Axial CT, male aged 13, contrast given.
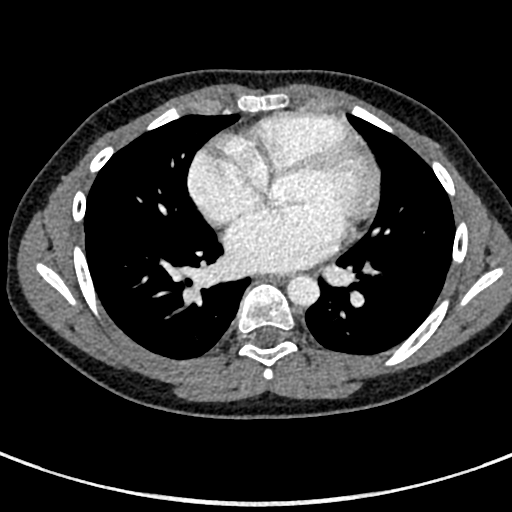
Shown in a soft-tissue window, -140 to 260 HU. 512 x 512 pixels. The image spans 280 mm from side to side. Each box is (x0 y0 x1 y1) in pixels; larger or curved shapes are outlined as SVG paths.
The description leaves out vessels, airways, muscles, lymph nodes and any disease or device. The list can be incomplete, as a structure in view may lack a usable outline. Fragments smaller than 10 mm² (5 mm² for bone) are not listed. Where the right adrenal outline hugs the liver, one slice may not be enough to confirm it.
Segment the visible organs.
Spinal canal: (255 325 280 347)
Right lung: outline M232 115L236 117L232 123L214 133L195 151L185 176L189 203L215 237L221 252L208 261L204 251L196 249L193 253L200 259L197 266L188 263L175 265L164 257L157 258V265L173 282L181 285V304L162 319L168 320L193 304L201 309L204 306L202 291L213 286L242 282L243 291L225 330L206 351L191 357H171L139 343L106 310L96 290L86 254L84 220L88 196L106 163L143 134L185 116Z with a hole M158 201L168 209L166 216L157 210Z with a hole M146 273L150 278L130 290L129 287Z with a hole M161 289H172L175 293L160 298L150 297Z; about 67.9 cm² on this slice
Left lung: outline M351 116L387 132L410 148L433 172L445 191L453 216L451 259L429 312L405 338L372 353H350L326 347L306 323V312L322 294V282L332 288H350L348 301L357 309L365 304L366 297L354 286L363 277L383 274L368 259L358 271L351 263H337L364 237L373 238L381 232L387 236L391 231L389 227L383 230L380 225H373L382 195V168L371 146L350 122Z; about 52.2 cm² on this slice
Heart: outline M286 110L337 114L349 123L377 166L380 182L377 205L366 230L334 259L297 272L245 271L227 257L219 236L189 192L188 176L196 155L214 135L251 116Z; about 72.9 cm² on this slice
Esophagus: (258 274 289 287)
Skeleton: outline M38 264H42L49 268L61 279L74 299V303H70L57 289L40 274L36 268Z; (72 192 85 220); outline M75 248H78L81 251L87 265V269L93 287L96 312L93 311L86 301L76 275V270L74 266Z; (90 147 112 171); (148 108 177 129); (238 92 288 111); (239 284 292 332); outline M283 342H291L295 345L296 349L278 358L269 366L248 355L240 354V350L247 344H250L260 349H269L274 348Z; (264 369 271 378); outline M356 106L362 108L381 120L389 126L391 130L388 131L354 114L352 111Z; outline M445 301L447 302V308L441 321L433 333L413 353L405 359L391 365L387 364V361L404 342Z; outline M435 162L440 164L446 170L451 178L454 188V192L452 194L446 190L436 175L433 168V164Z; (453 223 467 261); outline M497 268L501 269V274L493 282L480 290L463 305L461 302L462 299L474 284L485 274Z
Outer skin contour: outline M204 68L248 71L309 68L345 72L402 92L440 116L510 197V330L438 381L412 395L370 409L296 419H208L153 409L101 387L39 341L20 322L6 294L8 234L26 189L64 141L103 104L144 82Z